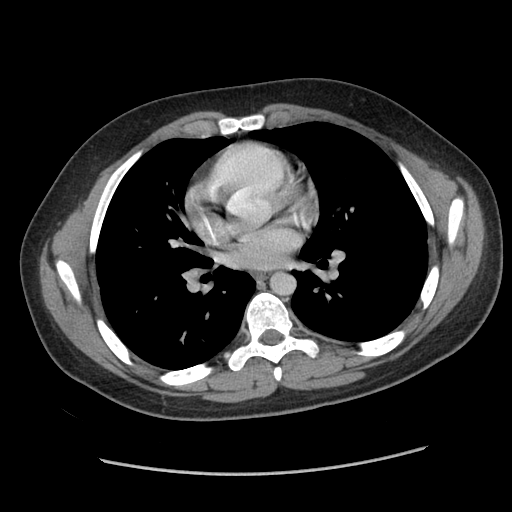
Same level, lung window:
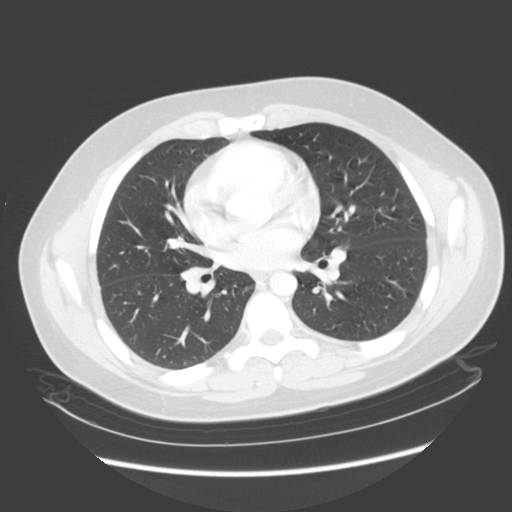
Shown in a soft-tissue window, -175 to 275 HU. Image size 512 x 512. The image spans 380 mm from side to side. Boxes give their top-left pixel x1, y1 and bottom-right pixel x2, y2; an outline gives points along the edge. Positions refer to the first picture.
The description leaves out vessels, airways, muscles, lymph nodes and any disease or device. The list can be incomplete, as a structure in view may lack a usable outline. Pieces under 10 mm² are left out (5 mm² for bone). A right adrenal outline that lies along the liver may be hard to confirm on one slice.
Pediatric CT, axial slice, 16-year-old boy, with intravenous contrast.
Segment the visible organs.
- Spinal canal: x1=262 y1=330 x2=279 y2=344
- Right lung: outline [215, 136, 226, 138, 228, 143, 195, 168, 185, 186, 182, 205, 167, 205, 200, 242, 188, 243, 179, 235, 170, 237, 167, 243, 171, 248, 186, 248, 212, 260, 210, 267, 190, 267, 180, 274, 191, 294, 205, 296, 213, 288, 214, 281, 204, 282, 201, 277, 211, 274, 219, 266, 245, 272, 253, 279, 255, 288, 245, 304, 237, 331, 226, 345, 200, 363, 169, 369, 136, 354, 112, 326, 102, 303, 96, 250, 116, 189, 146, 153, 173, 138, 204, 140] with a hole [208, 310, 210, 317, 205, 320, 203, 316] with a hole [186, 328, 188, 333, 182, 344, 177, 339]
- Left lung: outline [307, 122, 340, 126, 372, 142, 399, 171, 425, 222, 427, 268, 419, 294, 407, 315, 390, 331, 374, 339, 348, 341, 325, 335, 304, 323, 292, 308, 292, 297, 298, 286, 294, 272, 307, 271, 315, 275, 323, 285, 325, 301, 330, 303, 332, 297, 326, 285, 340, 275, 338, 267, 345, 260, 346, 252, 335, 247, 325, 259, 325, 268, 318, 266, 318, 259, 312, 262, 300, 256, 320, 218, 316, 184, 306, 164, 294, 152, 251, 134, 255, 130, 287, 128] with a hole [351, 205, 356, 208, 346, 221, 343, 213] with a hole [318, 285, 320, 291, 315, 294, 312, 290]
- Heart: outline [234, 143, 258, 144, 283, 152, 301, 163, 312, 181, 318, 202, 315, 221, 302, 246, 284, 261, 249, 269, 225, 265, 208, 253, 190, 225, 184, 208, 184, 195, 190, 181, 204, 162]
- Esophagus: x1=253 y1=271 x2=267 y2=280
- Bones: outline [59, 262, 64, 262, 69, 266, 73, 274, 75, 283, 77, 285, 79, 293, 78, 300, 72, 294, 60, 276, 57, 268, 57, 264]; outline [138, 152, 140, 154, 139, 156, 123, 174, 111, 195, 101, 222, 95, 248, 92, 250, 90, 248, 90, 233, 95, 212, 104, 189, 111, 176, 116, 170]; outline [99, 321, 103, 322, 125, 347, 127, 351, 127, 357, 130, 362, 129, 363, 122, 361, 110, 349, 100, 333, 98, 327]; x1=162 y1=365 x2=209 y2=385; x1=220 y1=116 x2=263 y2=133; outline [261, 293, 271, 294, 282, 303, 287, 311, 287, 318, 291, 323, 287, 335, 299, 340, 311, 340, 317, 347, 313, 357, 303, 350, 292, 349, 276, 362, 262, 356, 253, 355, 238, 370, 233, 370, 230, 367, 228, 362, 232, 354, 239, 348, 247, 346, 252, 340, 246, 315, 252, 300] with a hole [271, 327, 287, 337, 274, 346, 262, 345, 257, 339, 266, 328]; x1=273 y1=367 x2=281 y2=379; outline [395, 332, 401, 332, 403, 336, 399, 343, 389, 351, 375, 356, 365, 356, 360, 353, 363, 350, 362, 344, 364, 342, 376, 340]; outline [401, 166, 405, 168, 424, 195, 433, 216, 433, 223, 429, 222, 425, 218, 416, 198, 402, 173]; outline [433, 268, 436, 268, 438, 272, 437, 285, 430, 302, 425, 307, 421, 297, 421, 293, 424, 284]; x1=448 y1=199 x2=463 y2=242
- Skin surface: outline [291, 78, 338, 80, 377, 92, 421, 119, 468, 156, 484, 174, 499, 212, 503, 262, 495, 301, 477, 331, 455, 352, 396, 385, 340, 403, 267, 417, 220, 421, 155, 417, 124, 407, 65, 373, 45, 349, 34, 326, 22, 287, 20, 252, 34, 214, 69, 159, 100, 128, 142, 104, 187, 92]